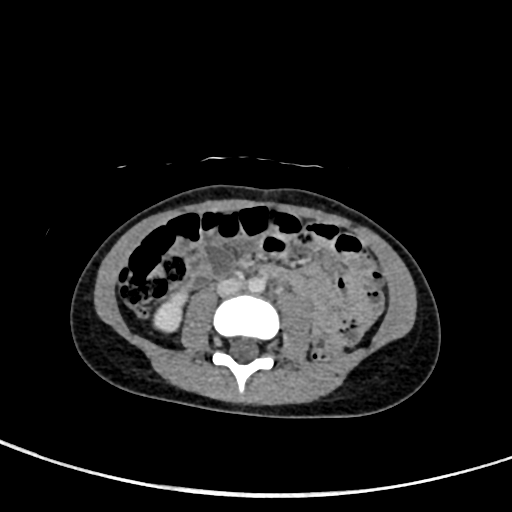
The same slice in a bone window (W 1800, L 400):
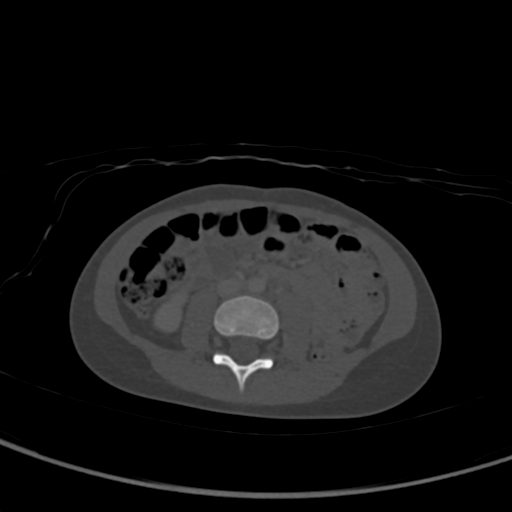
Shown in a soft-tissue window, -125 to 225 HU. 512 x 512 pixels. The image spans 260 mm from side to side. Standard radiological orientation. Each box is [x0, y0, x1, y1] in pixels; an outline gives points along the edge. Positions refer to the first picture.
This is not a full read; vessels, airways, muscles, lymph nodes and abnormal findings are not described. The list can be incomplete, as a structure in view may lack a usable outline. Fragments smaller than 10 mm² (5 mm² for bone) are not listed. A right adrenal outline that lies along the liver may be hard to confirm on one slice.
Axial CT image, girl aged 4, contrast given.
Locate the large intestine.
Outline 187,212 196,212 199,215 199,237 195,240 179,238 167,250 169,255 181,254 185,258 187,275 149,317 140,318 120,298 117,288 118,272 149,231 166,220; [312, 346, 345, 363].
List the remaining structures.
Right kidney: [154, 293, 187, 331]
Small intestine: outline 253,205 273,206 334,223 353,232 367,244 383,276 384,306 355,345 315,344 311,337 313,309 308,299 259,270 268,263 289,270 309,263 315,253 301,245 292,245 285,256 277,257 249,246 238,251 224,243 223,248 236,259 236,272 191,292 178,289 187,279 189,269 183,253 169,252 173,245 179,240 195,242 200,238 203,212
Bones: outline 217,352 228,355 236,363 240,365 247,365 258,358 266,357 271,358 273,364 269,369 260,368 251,373 246,378 243,389 241,391 236,377 230,368 226,365 214,363 212,358 213,355; [214, 295, 278, 339]
Skin surface: outline 219,184 295,188 327,196 368,217 405,247 429,285 440,326 435,365 413,394 392,407 362,416 261,417 137,395 112,385 86,364 72,337 70,308 76,284 93,254 118,227 146,208 187,190